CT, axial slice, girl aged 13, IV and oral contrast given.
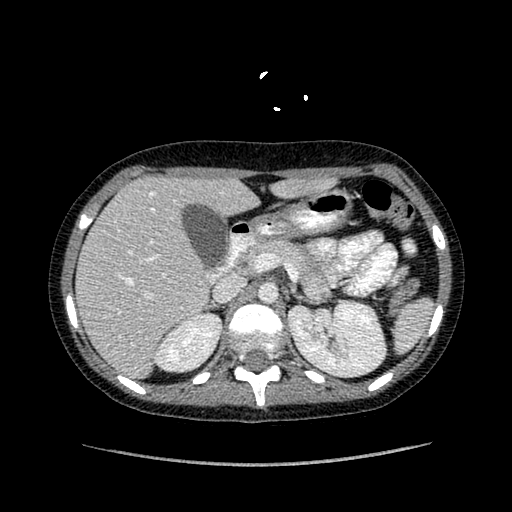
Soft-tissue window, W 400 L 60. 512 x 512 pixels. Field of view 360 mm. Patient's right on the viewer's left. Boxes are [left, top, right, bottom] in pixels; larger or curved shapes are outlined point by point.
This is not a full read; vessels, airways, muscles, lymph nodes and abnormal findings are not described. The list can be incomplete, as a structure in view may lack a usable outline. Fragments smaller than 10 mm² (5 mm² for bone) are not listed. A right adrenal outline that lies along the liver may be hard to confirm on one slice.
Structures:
Vertebral canal at outline 253,349 260,349 266,353 268,357 268,363 265,368 261,370 250,370 245,365 244,356 248,351. Liver: outline 149,176 236,178 259,202 233,215 225,215 202,200 185,201 179,207 179,228 207,281 207,301 203,307 165,331 153,348 149,375 136,379 114,369 94,347 80,314 75,276 82,245 101,212 123,187; outline 331,176 335,177 337,180 330,187 299,197 279,197 275,195 270,189 270,186 273,183 280,180 311,179. Gallbladder: outline 188,202 209,204 219,213 225,222 228,238 226,255 222,263 212,271 207,271 203,267 191,248 182,228 180,215 183,206. Spleen: outline 421,298 429,298 433,303 427,325 420,338 410,349 404,353 397,354 394,350 393,330 398,312 405,304. Stomach: outline 331,190 345,192 352,202 352,211 349,217 338,227 307,235 277,237 259,237 254,232 252,222 257,216 279,211. Pancreas at outline 265,239 286,240 297,246 303,255 303,268 299,269 295,267 290,262 284,261 272,252 261,251 257,253 253,258 254,269 256,273 252,277 246,277 240,274 237,271 236,266 241,255 254,244; outline 308,274 318,277 329,288 331,292 329,297 319,300 311,300 306,296 303,289 303,279. Duodenum at outline 241,221 249,222 251,230 255,237 255,242 246,247 240,253 237,260 230,269 213,283 210,284 208,278 223,266 228,257 230,246 230,228 235,223. Small bowel at outline 371,229 379,230 383,241 393,244 397,264 408,269 395,287 381,287 366,296 355,297 340,288 331,287 319,276 306,272 301,246 305,241 319,236 338,241; outline 407,236 412,238 416,247 415,253 410,256 405,255 401,244 401,240. Large bowel at outline 370,178 376,178 387,183 400,196 414,206 415,217 407,229 400,230 385,218 376,220 371,217 361,197 361,186 364,181; outline 409,274 412,274 418,279 419,287 413,296 404,303 393,315 391,315 390,308 388,306 390,299. Right adrenal at [206, 302, 219, 308]. The left adrenal is at [296, 294, 311, 303]. The right kidney is at outline 204,313 214,314 221,321 220,336 212,353 201,364 188,371 171,372 158,367 154,361 154,355 162,339 181,322. The left kidney is at outline 344,302 364,304 374,311 386,345 385,356 377,367 351,377 327,373 309,362 296,346 287,320 294,306 312,310 322,308 331,312 336,305. Bone at outline 68,296 71,297 76,312 77,326 75,327 70,321 66,308 66,298; [79, 214, 91, 228]; outline 120,375 138,384 144,389 145,392 140,394 124,385 118,379 118,376; [193, 372, 209, 384]; outline 249,304 258,304 269,308 279,318 281,322 281,327 276,330 272,335 259,329 254,329 250,333 244,333 231,328 229,325 234,316 234,313 242,306; outline 272,366 278,367 279,377 277,380 270,380 266,384 264,390 264,403 262,405 259,405 256,401 255,394 251,385 245,380 237,379 235,370 236,368 240,367 246,371 252,372 257,375 269,369; [305, 370, 324, 383]; outline 387,373 390,373 392,375 387,382 374,390 370,390 368,388 371,383; outline 439,305 442,308 441,319 435,331 429,334 428,332 432,320 431,319 436,308; outline 434,225 437,226 442,233 445,243 443,248 438,247 434,241 432,229. The body surface (skin) is at outline 190,140 362,142 397,154 420,174 449,215 461,247 464,272 461,308 453,333 436,363 421,380 392,402 371,411 299,421 237,423 230,420 193,421 136,411 108,397 83,375 66,351 50,310 48,274 60,226 86,187 115,162 146,148.